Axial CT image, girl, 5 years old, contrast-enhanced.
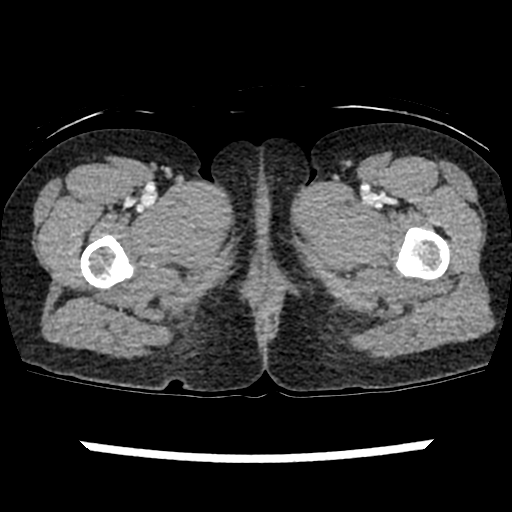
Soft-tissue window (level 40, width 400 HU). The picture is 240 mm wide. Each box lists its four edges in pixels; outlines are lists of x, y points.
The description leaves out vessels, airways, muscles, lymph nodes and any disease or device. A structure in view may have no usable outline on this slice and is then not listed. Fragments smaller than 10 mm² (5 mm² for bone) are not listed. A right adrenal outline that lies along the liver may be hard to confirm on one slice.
Structures:
Right proximal femur: left=80, top=235, right=133, bottom=288
Left proximal femur: left=396, top=227, right=449, bottom=279
Skin surface: outline (380, 121) (421, 124) (463, 141) (490, 165) (509, 207) (510, 301) (493, 348) (476, 371) (430, 385) (386, 392) (356, 389) (303, 392) (260, 381) (221, 392) (171, 388) (141, 393) (93, 386) (50, 374) (30, 363) (20, 351) (1, 302) (1, 211) (28, 170) (55, 144) (93, 129) (141, 128) (171, 135) (200, 156) (208, 158) (234, 142) (282, 138) (311, 144) (342, 128)